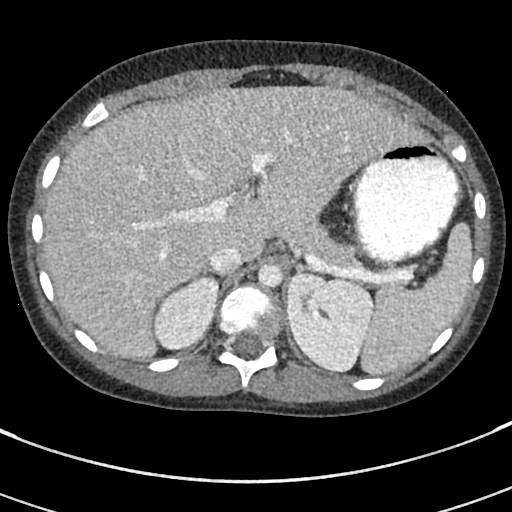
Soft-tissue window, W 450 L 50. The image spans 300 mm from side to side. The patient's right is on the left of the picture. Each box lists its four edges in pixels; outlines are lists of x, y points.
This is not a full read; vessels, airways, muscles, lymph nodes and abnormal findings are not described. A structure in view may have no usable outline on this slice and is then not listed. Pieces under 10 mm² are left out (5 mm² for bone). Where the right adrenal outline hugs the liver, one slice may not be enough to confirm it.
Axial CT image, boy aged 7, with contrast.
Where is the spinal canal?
Outline (244, 332) (256, 333) (260, 336) (262, 340) (263, 348) (261, 352) (254, 358) (245, 359) (239, 357) (234, 352) (234, 338) (236, 335).
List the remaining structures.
Liver: outline (266, 86) (347, 89) (402, 118) (432, 141) (403, 141) (376, 151) (342, 181) (316, 218) (279, 236) (266, 238) (263, 248) (254, 258) (228, 273) (219, 276) (202, 273) (172, 289) (158, 303) (151, 319) (151, 330) (158, 346) (154, 354) (129, 357) (105, 348) (62, 304) (44, 256) (46, 207) (52, 184) (66, 154) (88, 132) (128, 110) (223, 88)
Spleen: outline (459, 222) (469, 225) (471, 268) (455, 315) (424, 352) (407, 366) (383, 374) (366, 373) (359, 362) (374, 312) (376, 293) (387, 288) (415, 288) (430, 279) (442, 263) (452, 228)
Stomach: outline (410, 143) (428, 144) (441, 152) (455, 171) (463, 194) (448, 226) (431, 248) (405, 261) (381, 263) (367, 256) (358, 243) (352, 205) (354, 185) (358, 174) (372, 157) (393, 146)
Pancreas: outline (311, 223) (323, 224) (330, 237) (337, 242) (350, 242) (355, 244) (361, 253) (365, 267) (362, 269) (340, 267) (323, 261) (294, 246) (288, 239) (289, 234) (296, 228)
Left adrenal gland: left=290, top=258, right=324, bottom=273
Right kidney: outline (204, 276) (213, 276) (218, 283) (215, 304) (206, 328) (189, 345) (177, 350) (166, 349) (157, 339) (153, 328) (159, 306) (166, 297) (176, 290)
Left kidney: outline (302, 273) (327, 281) (336, 278) (349, 280) (363, 287) (371, 298) (371, 315) (356, 360) (346, 371) (332, 371) (316, 364) (302, 352) (294, 339) (287, 318) (287, 294) (291, 278)
Bones: left=32, top=215, right=42, bottom=241; left=40, top=272, right=53, bottom=299; outline (55, 156) (59, 158) (58, 168) (52, 181) (46, 187) (44, 187) (42, 184) (44, 170) (49, 161); left=75, top=330, right=97, bottom=351; outline (100, 103) (103, 104) (107, 112) (107, 116) (92, 125) (84, 125) (84, 121) (87, 116); left=149, top=359, right=177, bottom=371; outline (271, 346) (274, 349) (276, 361) (270, 366) (262, 367) (254, 371) (249, 377) (247, 384) (245, 386) (242, 384) (242, 377) (239, 370) (234, 365) (230, 363) (224, 363) (219, 359) (220, 356) (227, 351) (244, 361) (252, 361) (258, 359); outline (245, 287) (251, 287) (259, 290) (268, 298) (271, 307) (269, 307) (267, 311) (257, 314) (255, 318) (256, 325) (252, 327) (249, 325) (239, 331) (229, 333) (221, 327) (223, 321) (221, 314) (222, 305) (225, 299) (233, 291) (238, 288); left=354, top=378, right=382, bottom=390; left=430, top=328, right=451, bottom=352; left=452, top=146, right=465, bottom=161; left=472, top=258, right=483, bottom=282; left=474, top=193, right=485, bottom=218
Skin surface: outline (229, 39) (329, 42) (356, 46) (393, 58) (413, 68) (439, 88) (463, 114) (485, 148) (499, 182) (505, 212) (506, 239) (501, 279) (489, 316) (471, 348) (441, 381) (421, 395) (386, 410) (337, 417) (156, 407) (119, 399) (85, 385) (53, 359) (34, 333) (14, 281) (7, 229) (12, 187) (31, 142) (82, 86) (109, 67) (160, 48)